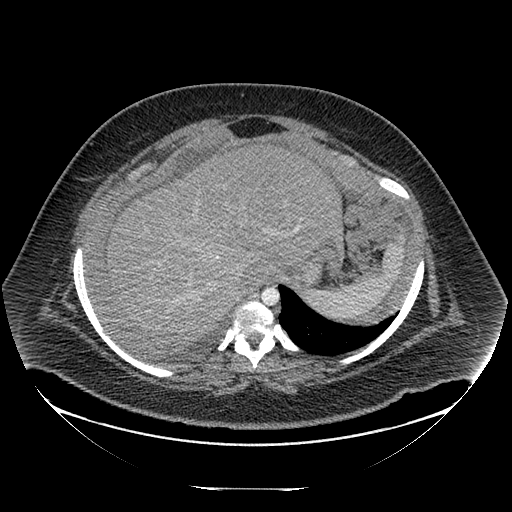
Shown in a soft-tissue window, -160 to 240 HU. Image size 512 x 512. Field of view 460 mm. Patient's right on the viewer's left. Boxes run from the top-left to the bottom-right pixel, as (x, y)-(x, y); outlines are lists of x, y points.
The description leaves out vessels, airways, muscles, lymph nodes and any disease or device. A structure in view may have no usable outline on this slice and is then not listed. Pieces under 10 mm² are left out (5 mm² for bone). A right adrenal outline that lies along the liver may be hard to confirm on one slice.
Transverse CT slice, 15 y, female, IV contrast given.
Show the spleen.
Outline (401, 233) (406, 239) (402, 266) (389, 292) (373, 308) (351, 319) (335, 320) (317, 312) (302, 298) (301, 293) (307, 290) (319, 289) (335, 292) (377, 276) (381, 271) (387, 246) (390, 243) (395, 243).
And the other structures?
Liver: outline (251, 144) (288, 148) (311, 159) (330, 175) (341, 204) (341, 262) (332, 242) (321, 243) (289, 276) (277, 272) (265, 275) (252, 297) (237, 300) (195, 338) (183, 343) (163, 343) (147, 337) (127, 321) (110, 285) (106, 252) (113, 222) (134, 201) (190, 174) (215, 154)
Vertebral canal: (245, 331)-(261, 345)
Left lung: outline (281, 287) (291, 290) (313, 312) (336, 324) (358, 328) (373, 328) (385, 321) (388, 321) (388, 324) (373, 339) (349, 351) (329, 355) (307, 351) (295, 343) (281, 325) (279, 320) (283, 310)
Stomach: (292, 261)-(322, 285)
Bone: outline (78, 250) (80, 250) (82, 253) (82, 273) (84, 277) (86, 294) (102, 329) (102, 332) (123, 352) (135, 360) (155, 368) (167, 370) (170, 372) (169, 375) (155, 375) (127, 361) (119, 355) (95, 329) (81, 303) (74, 281) (74, 260); outline (250, 302) (258, 302) (271, 312) (272, 320) (265, 326) (272, 329) (278, 325) (296, 349) (293, 350) (286, 348) (275, 336) (273, 338) (273, 347) (260, 358) (255, 367) (245, 355) (236, 350) (235, 341) (233, 339) (223, 349) (219, 348) (227, 332) (235, 326) (235, 322) (238, 322) (240, 326) (239, 331) (244, 335) (244, 339) (250, 349) (255, 351) (259, 348) (264, 334) (252, 328) (258, 317) (252, 311) (243, 308); outline (421, 262) (423, 264) (423, 274) (420, 288) (412, 306) (401, 323) (384, 341) (371, 352) (353, 361) (349, 361) (347, 363) (345, 362) (344, 361) (347, 358) (355, 356) (365, 350) (391, 325) (400, 312) (410, 289) (417, 268); outline (385, 178) (399, 184) (405, 190) (407, 197) (403, 197) (383, 187) (381, 185) (381, 181)
Body surface (skin): outline (219, 82) (289, 84) (333, 92) (377, 112) (414, 143) (452, 196) (506, 296) (504, 317) (494, 349) (473, 382) (447, 383) (412, 393) (377, 411) (335, 423) (250, 431) (206, 429) (138, 415) (96, 399) (25, 364) (9, 323) (2, 283) (64, 169) (92, 133) (127, 106) (173, 88)